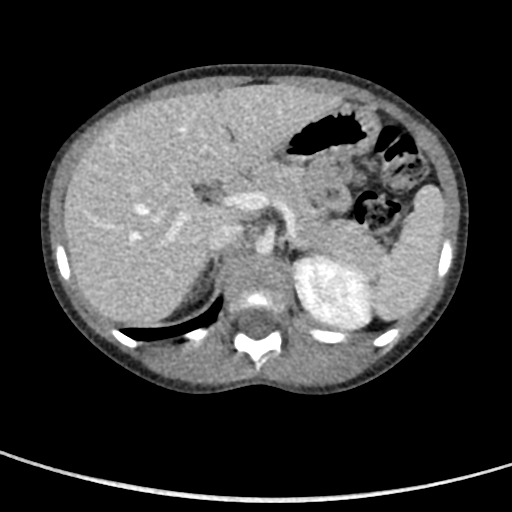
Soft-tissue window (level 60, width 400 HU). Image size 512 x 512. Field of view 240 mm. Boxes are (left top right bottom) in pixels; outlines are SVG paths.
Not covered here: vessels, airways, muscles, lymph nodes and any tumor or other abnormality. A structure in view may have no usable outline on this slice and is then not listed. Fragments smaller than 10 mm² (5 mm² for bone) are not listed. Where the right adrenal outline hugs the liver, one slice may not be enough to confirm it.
CT, axial slice, 5-year-old female, with contrast.
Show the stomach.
Outline M349 103L365 106L377 118L379 125L377 135L369 149L358 154L335 153L304 160L285 158L278 153L285 138L297 127Z.
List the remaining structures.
Vertebral canal: (237 309 275 338)
Right lung: outline M216 303L217 306L214 313L202 325L194 327L188 331L178 333L176 335H168L166 337H158L156 339H137L125 333V331L130 328L149 330L151 328H171L173 326H179L195 318H199Z
Liver: outline M251 85L305 87L334 94L343 101L294 125L279 142L272 158L263 165L228 179L193 180L191 190L199 201L232 212L236 222L208 234L209 249L199 271L166 315L149 322H121L104 316L88 302L78 286L64 232L68 184L82 154L105 128L136 108L177 96Z
Spleen: outline M428 185L438 189L443 203L442 233L435 275L428 292L412 310L398 319L385 320L374 311L372 286L402 234L414 208L416 195Z
Pancreas: outline M275 162L303 168V188L311 203L327 218L354 223L384 249L385 259L371 282L355 263L297 246L294 242L296 213L282 198L258 188L233 192L224 188L228 182Z
Small bowel: outline M340 155L349 156L356 167L367 174V179L354 193L347 209L343 212H335L318 204L310 197L305 185V177L309 163L312 160Z
Large bowel: outline M388 122L399 124L410 133L427 157L432 172L411 193L401 218L391 232L378 239L348 212L357 194L375 182L377 161L374 150L382 127Z
Right adrenal: outline M213 252H218L220 255L219 266L213 281L201 299L200 296L204 286L203 283L201 284L195 295L189 299V293L198 280L210 255Z
Left kidney: outline M299 258L338 261L357 268L365 277L369 291L371 317L368 323L360 328L342 330L327 327L311 317L302 307L296 290L293 267Z
Bone: (56 246 69 279); (112 330 136 347); (186 329 206 341); outline M274 332H277L279 334L281 340L279 345V351L278 352L274 349H271L262 354L257 361L260 362L264 358L265 360L258 367L257 363L246 351H239L234 344L235 338L238 334H243L257 341L267 337Z; (246 293 270 305); (311 330 344 342); (374 329 397 345); (438 242 451 275)
Body surface (skin): outline M236 63L321 66L375 82L403 98L436 126L453 149L463 172L468 200V232L457 287L439 319L405 357L356 387L320 395L261 386L205 394L167 389L127 370L91 343L69 319L50 285L42 253L40 205L49 166L66 138L104 105L145 82L187 68Z